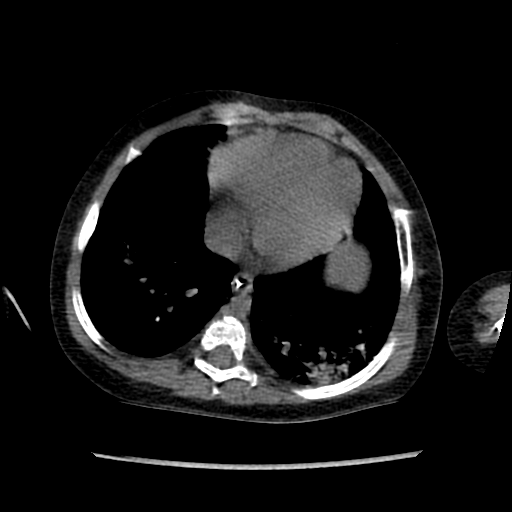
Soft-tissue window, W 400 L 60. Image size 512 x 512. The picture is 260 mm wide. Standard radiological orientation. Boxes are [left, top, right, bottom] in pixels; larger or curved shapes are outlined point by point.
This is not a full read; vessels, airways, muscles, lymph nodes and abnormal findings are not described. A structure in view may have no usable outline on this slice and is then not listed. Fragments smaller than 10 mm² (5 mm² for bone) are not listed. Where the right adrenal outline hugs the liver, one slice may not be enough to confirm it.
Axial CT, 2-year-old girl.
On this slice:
- Right lung: outline 209,125 218,125 224,130 205,147 199,159 207,182 202,239 208,250 234,266 229,282 231,294 194,335 174,349 152,356 124,351 98,330 84,304 80,280 86,247 96,229 106,197 129,164 169,132 with a hole 189,287 198,289 191,298 183,294
- Liver: outline 271,128 277,128 278,131 268,149 233,178 223,192 213,196 210,192 208,181 208,159 214,146 224,139; outline 345,240 357,240 361,242 366,246 371,255 373,265 372,272 365,289 360,293 337,289 324,283 323,271 328,254 333,248
- Spinal canal: outline 219,346 225,346 229,348 232,352 231,361 229,365 224,369 219,369 215,367 209,360 210,353
- Esophagus: [231, 272, 252, 292]
- Heart: outline 287,129 318,136 357,163 361,173 359,203 345,234 325,252 281,271 255,271 249,218 234,199 233,184
- Left lung: outline 365,171 372,175 382,191 395,230 400,292 391,329 380,349 355,372 350,371 346,363 323,362 311,368 307,383 286,379 269,365 252,340 249,316 254,280 262,274 282,272 320,259 323,279 328,286 345,291 364,286 370,276 371,261 366,248 354,237 354,222
- Skeleton: outline 74,293 79,295 89,320 100,336 98,338 99,343 94,341 89,336 80,323 74,309; outline 94,204 97,204 97,218 95,226 84,245 80,249 78,247 79,234 84,221 91,207; [126, 147, 138, 162]; outline 197,359 202,360 207,364 220,370 233,368 239,365 243,367 250,375 256,376 255,384 252,385 247,379 241,377 231,377 221,381 217,381 196,365 195,361; outline 225,316 231,316 234,318 243,328 245,341 243,344 240,359 236,357 232,347 226,342 219,343 210,349 206,349 202,344 202,340 210,326 215,322 221,322; outline 391,342 393,342 392,349 385,361 371,376 359,385 342,393 321,398 306,398 297,393 297,391 333,385 352,377 365,368 382,349; outline 397,209 407,211 406,219 409,228 409,244 411,249 412,260 412,277 409,286 402,280 402,265 400,259 398,233 396,231 398,228 398,224 394,216 394,212
- Outer skin contour: outline 212,89 334,106 366,122 389,143 409,171 426,206 439,248 446,293 453,296 490,274 510,274 510,302 493,349 481,366 466,365 445,344 439,343 414,385 396,401 336,417 295,423 240,421 133,405 106,393 74,366 58,341 50,309 52,254 68,200 100,149 131,117 172,96